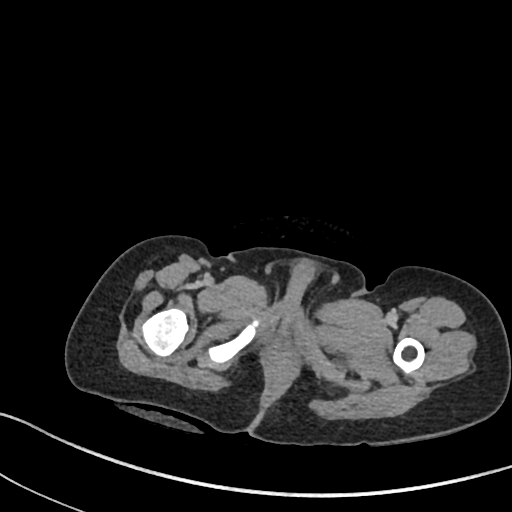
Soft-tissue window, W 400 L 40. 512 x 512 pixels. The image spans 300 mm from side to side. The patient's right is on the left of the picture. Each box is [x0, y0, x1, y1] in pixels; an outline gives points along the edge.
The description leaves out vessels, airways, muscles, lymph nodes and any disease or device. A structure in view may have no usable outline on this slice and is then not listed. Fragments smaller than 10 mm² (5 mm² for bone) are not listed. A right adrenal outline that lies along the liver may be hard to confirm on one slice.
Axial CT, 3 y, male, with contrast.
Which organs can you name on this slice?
Right proximal femur and left proximal femur.
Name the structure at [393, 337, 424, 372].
Left proximal femur.
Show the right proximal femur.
At [143, 309, 188, 356].
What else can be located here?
Other bones: outline 253,324 255,324 254,334 251,339 230,358 224,361 215,361 212,359 210,356 210,350 213,347 219,346 235,339 248,326
Outer skin contour: outline 164,235 182,235 198,240 212,256 218,258 234,249 248,251 254,247 279,246 343,261 362,272 368,290 380,285 392,272 408,266 431,268 456,276 491,302 510,336 510,394 487,419 448,435 393,445 306,447 278,445 246,435 222,433 178,410 147,403 106,400 81,390 70,379 64,356 68,333 80,308 103,273 120,255 144,240